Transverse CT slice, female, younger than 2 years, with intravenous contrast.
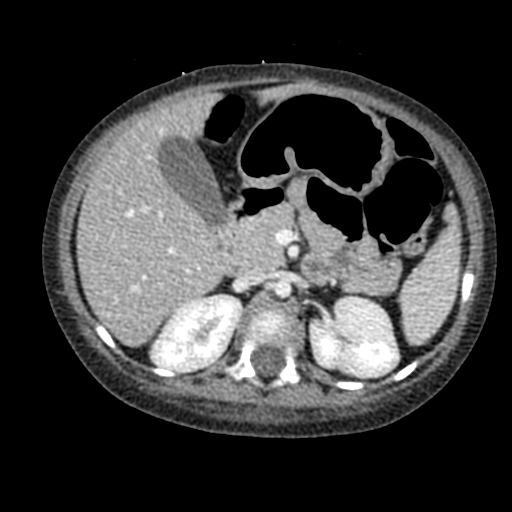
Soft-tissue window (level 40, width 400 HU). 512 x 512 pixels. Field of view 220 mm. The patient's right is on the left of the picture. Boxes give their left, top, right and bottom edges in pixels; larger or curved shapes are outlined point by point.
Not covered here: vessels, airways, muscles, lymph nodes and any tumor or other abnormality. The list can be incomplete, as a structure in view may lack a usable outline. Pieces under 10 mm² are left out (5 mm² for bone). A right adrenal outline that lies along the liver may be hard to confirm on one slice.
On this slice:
[{"structure": "liver", "location": ["outline (204, 94) (219, 94) (221, 98) (213, 104) (198, 130) (178, 130) (162, 135) (153, 151) (153, 164) (163, 184) (197, 217) (215, 243) (224, 270) (211, 288) (172, 309) (143, 342) (129, 345) (121, 341) (96, 314) (82, 287) (76, 252) (76, 228) (82, 200) (98, 163) (132, 125) (155, 110)"]},
{"structure": "right kidney", "location": ["outline (221, 294) (233, 296) (241, 304) (239, 317) (222, 353) (209, 365) (196, 370) (171, 371) (155, 365) (148, 351) (170, 316) (190, 301)"]},
{"structure": "gallbladder", "location": ["outline (180, 132) (190, 136) (199, 146) (219, 186) (227, 210) (227, 220) (220, 243) (214, 239) (198, 215) (166, 185) (156, 168) (155, 152) (159, 142) (169, 134)"]},
{"structure": "large intestine", "location": ["left=203, top=92, right=245, bottom=145", "outline (389, 113) (408, 121) (431, 142) (437, 154) (436, 167) (444, 180) (445, 196) (425, 229) (423, 250) (418, 254) (383, 259) (375, 242) (366, 234) (362, 198) (392, 157) (390, 140) (383, 125) (383, 118)"]},
{"structure": "duodenum", "location": ["outline (247, 184) (282, 184) (286, 190) (286, 200) (280, 205) (267, 207) (262, 217) (242, 234) (241, 238) (247, 250) (248, 271) (238, 276) (233, 275) (226, 265) (223, 253) (223, 239) (229, 220) (228, 206) (238, 198) (240, 190)"]},
{"structure": "stomach", "location": ["outline (306, 90) (339, 94) (363, 105) (379, 119) (389, 145) (389, 157) (362, 193) (345, 189) (314, 170) (298, 170) (270, 181) (249, 181) (239, 174) (236, 159) (250, 128) (278, 99)"]},
{"structure": "pancreas", "location": ["outline (284, 205) (290, 206) (293, 210) (291, 226) (279, 228) (274, 235) (275, 240) (283, 246) (283, 261) (270, 268) (258, 268) (252, 266) (250, 262) (249, 247) (245, 239) (246, 234) (265, 219) (268, 210) (277, 209)"]},
{"structure": "spinal canal", "location": ["left=250, top=345, right=284, bottom=376"]},
{"structure": "small intestine", "location": ["outline (312, 173) (360, 198) (362, 231) (372, 243) (377, 257) (383, 262) (399, 260) (402, 264) (392, 293) (347, 292) (337, 276) (319, 285) (301, 272) (301, 260) (310, 250) (310, 244) (298, 220) (297, 208) (288, 198) (287, 188) (294, 176)"]},
{"structure": "left kidney", "location": ["outline (346, 295) (374, 302) (386, 311) (391, 320) (399, 362) (385, 375) (376, 378) (354, 377) (323, 367) (316, 361) (308, 335) (310, 318) (323, 321) (342, 344) (350, 343) (333, 312) (336, 300)"]},
{"structure": "spleen", "location": ["outline (449, 201) (457, 208) (461, 232) (457, 290) (440, 328) (426, 342) (413, 345) (407, 341) (404, 333) (400, 293) (408, 274) (440, 235) (444, 209)"]},
{"structure": "skeleton", "location": ["left=97, top=326, right=113, bottom=346", "left=156, top=370, right=170, bottom=375", "left=229, top=341, right=254, bottom=378", "left=257, top=312, right=288, bottom=335", "left=277, top=356, right=298, bottom=384", "left=337, top=382, right=362, bottom=389", "left=395, top=362, right=415, bottom=379", "left=462, top=273, right=473, bottom=300"]},
{"structure": "outer skin contour", "location": ["outline (256, 62) (296, 62) (344, 70) (406, 94) (430, 109) (457, 134) (477, 162) (487, 185) (495, 219) (497, 259) (493, 294) (482, 329) (463, 363) (434, 396) (404, 417) (382, 427) (345, 435) (284, 439) (218, 434) (159, 419) (121, 401) (91, 375) (70, 346) (52, 311) (42, 269) (44, 221) (56, 180) (78, 143) (109, 112) (152, 86) (207, 66)"]}]